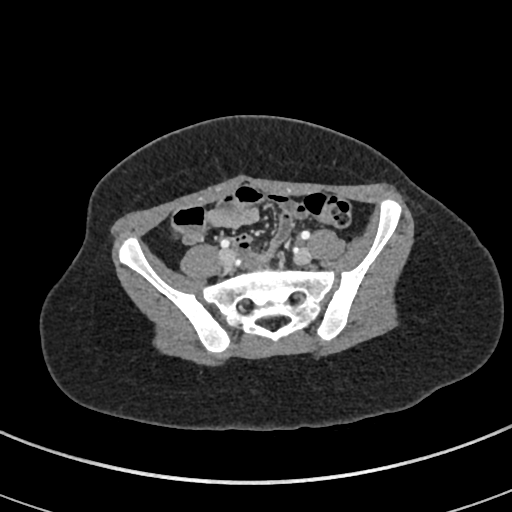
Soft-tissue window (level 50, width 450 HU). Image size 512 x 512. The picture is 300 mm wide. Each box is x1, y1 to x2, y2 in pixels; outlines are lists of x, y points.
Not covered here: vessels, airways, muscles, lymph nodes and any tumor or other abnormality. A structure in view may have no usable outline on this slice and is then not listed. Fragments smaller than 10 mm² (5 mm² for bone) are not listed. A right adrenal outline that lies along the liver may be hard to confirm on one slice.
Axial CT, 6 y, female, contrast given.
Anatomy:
Small intestine: outline [241, 184, 252, 186, 267, 194, 288, 196, 300, 202, 308, 213, 305, 219, 293, 220, 290, 234, 274, 253, 269, 266, 262, 270, 249, 270, 244, 267, 231, 246, 231, 238, 246, 232, 253, 237, 250, 249, 256, 253, 263, 252, 278, 227, 280, 207, 273, 201, 265, 199, 259, 205, 259, 220, 256, 223, 238, 228, 213, 227, 206, 233, 182, 232, 176, 230, 170, 222, 171, 215, 179, 208, 204, 206, 208, 211, 212, 210, 220, 198]
Large intestine: x1=172 y1=232 x2=203 y2=245; x1=302 y1=191 x2=352 y2=229
Skeleton: outline [129, 238, 137, 240, 146, 261, 160, 279, 175, 290, 193, 294, 226, 333, 229, 343, 222, 351, 210, 351, 200, 339, 186, 315, 140, 273, 120, 260, 119, 250]; outline [273, 271, 331, 272, 334, 275, 331, 287, 317, 303, 317, 314, 301, 328, 276, 340, 246, 332, 239, 320, 229, 323, 218, 306, 204, 297, 205, 288, 230, 278] with a hole [298, 290, 303, 291, 306, 298, 294, 308, 285, 301, 292, 292] with a hole [243, 297, 250, 298, 259, 306, 249, 316, 241, 316, 235, 310, 236, 303] with a hole [269, 315, 287, 315, 291, 321, 274, 332, 254, 322]; outline [385, 200, 392, 200, 401, 208, 397, 224, 363, 275, 349, 308, 345, 325, 332, 338, 328, 340, 323, 339, 318, 334, 318, 329, 334, 293, 340, 286, 341, 274, 357, 267, 370, 251, 379, 225, 381, 203]
Outer skin contour: outline [242, 114, 303, 120, 355, 138, 389, 158, 472, 229, 495, 263, 504, 302, 499, 339, 479, 368, 402, 411, 344, 425, 281, 431, 198, 431, 148, 425, 88, 409, 61, 390, 48, 371, 42, 354, 40, 313, 46, 296, 80, 246, 88, 202, 95, 187, 120, 161, 160, 136, 197, 122]